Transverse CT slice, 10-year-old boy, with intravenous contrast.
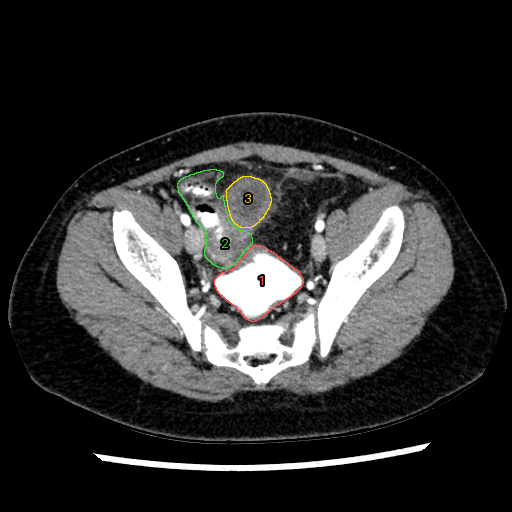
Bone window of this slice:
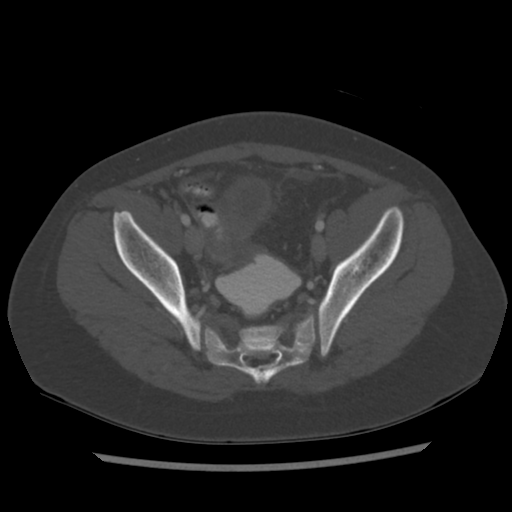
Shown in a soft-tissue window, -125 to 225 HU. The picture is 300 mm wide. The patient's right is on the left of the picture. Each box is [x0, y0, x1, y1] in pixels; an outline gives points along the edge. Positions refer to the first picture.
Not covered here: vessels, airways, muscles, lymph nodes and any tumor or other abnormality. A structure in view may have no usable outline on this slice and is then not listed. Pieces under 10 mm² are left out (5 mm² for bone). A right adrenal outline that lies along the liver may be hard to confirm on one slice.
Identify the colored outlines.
1: rectum
2: small intestine
3: urinary bladder
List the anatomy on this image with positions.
Small intestine: outline 209,169 223,172 223,176 215,184 215,192 218,198 223,195 229,221 240,230 249,232 252,237 252,243 237,261 226,268 212,264 205,257 206,233 195,221 177,187 181,178
Urinary bladder: [226, 176, 271, 227]
Rectum: outline 254,245 267,248 291,265 300,273 303,283 290,297 261,318 251,321 218,293 214,279 220,273 233,268
Skeleton: outline 123,210 127,210 136,223 176,262 182,278 187,308 201,327 200,349 195,350 190,345 180,324 172,321 175,318 120,259 113,238 113,215 114,212; outline 310,314 313,315 314,320 315,340 306,360 280,370 266,382 257,383 249,374 235,367 217,365 208,359 206,354 208,349 204,342 206,329 213,330 226,348 232,350 241,341 241,330 262,326 280,326 283,329 277,341 291,348 294,344 296,325 with a hole 256,352 272,352 278,355 272,363 253,368 248,366 242,358 244,355; outline 393,206 401,211 404,222 397,255 391,265 360,296 341,322 329,350 323,356 320,352 318,306 325,295 334,267 367,238 382,214
Outer skin contour: outline 246,112 299,114 349,128 414,158 446,186 491,259 506,296 493,349 474,383 414,417 378,429 281,443 192,443 147,435 90,415 43,389 33,379 12,332 8,312 10,291 24,253 60,197 84,172 114,154 189,124